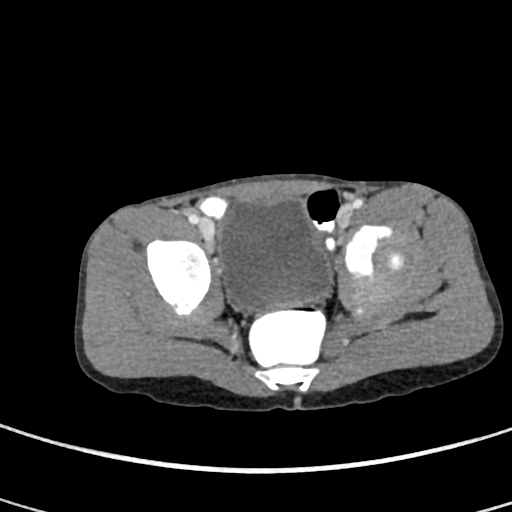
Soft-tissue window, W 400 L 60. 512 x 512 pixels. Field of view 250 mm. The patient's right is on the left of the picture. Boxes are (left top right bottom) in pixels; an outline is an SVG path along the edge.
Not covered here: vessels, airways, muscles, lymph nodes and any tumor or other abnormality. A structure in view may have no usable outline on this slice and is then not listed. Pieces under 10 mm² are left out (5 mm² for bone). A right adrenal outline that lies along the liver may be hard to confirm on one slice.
CT, axial slice, 5-year-old male, contrast given.
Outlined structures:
The small intestine is at (198 195 231 220). Urinary bladder at outline M279 197H300L304 200L308 219L318 231L329 261L332 276L329 291L313 301L277 304L259 312L239 310L230 303L226 293L218 229L236 203L243 200L264 202Z. Rectum: outline M303 304L321 309L325 316V334L318 358L306 365L281 362L267 368L261 367L254 358L248 342V332L252 322L258 315L273 307Z. Large intestine: (306 188 340 252). The left femoral head is at (386 251 405 270). The other bones are at outline M155 240L191 242L197 245L205 255L210 272L208 289L188 314L177 313L175 310L177 306L167 302L154 283L148 268L147 247Z; (255 367 318 390); outline M365 225L385 226L391 230V233L388 236H383L376 240V246L371 254V275L357 276L348 269L346 264V248L354 235Z. Skin surface at outline M288 172L348 181L414 182L454 200L473 227L501 308L503 332L493 358L478 371L448 383L369 403L315 411H222L198 406L182 407L118 393L91 379L76 355L74 316L80 262L92 233L113 212L135 202L232 178Z.